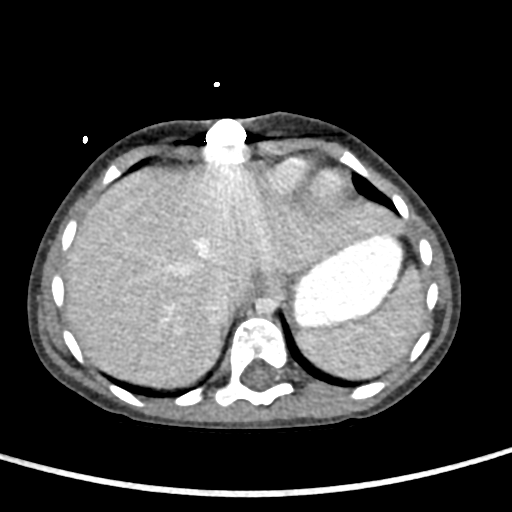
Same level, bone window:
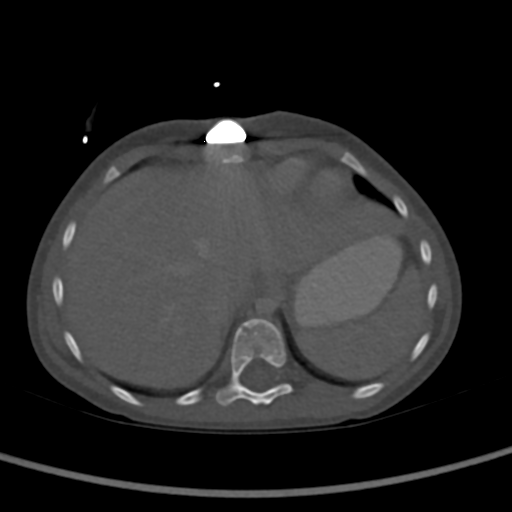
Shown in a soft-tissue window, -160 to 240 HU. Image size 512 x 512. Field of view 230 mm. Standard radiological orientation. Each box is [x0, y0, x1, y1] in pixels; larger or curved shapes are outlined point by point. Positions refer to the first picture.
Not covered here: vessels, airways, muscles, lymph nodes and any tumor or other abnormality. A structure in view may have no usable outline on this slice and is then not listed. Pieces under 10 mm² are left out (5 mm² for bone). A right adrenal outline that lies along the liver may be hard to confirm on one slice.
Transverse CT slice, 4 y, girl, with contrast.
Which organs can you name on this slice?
Liver, vertebral canal, esophagus, heart, stomach, spleen and left lung.
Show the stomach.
Outline 378,231 393,234 403,251 399,279 379,309 354,323 299,329 290,308 290,294 297,279 334,250; area 15.6 cm².
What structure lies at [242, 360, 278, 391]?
Vertebral canal.
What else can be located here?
- Liver: outline 226,165 246,166 259,171 273,190 286,196 310,198 332,205 369,202 391,213 403,226 401,229 375,229 353,237 296,271 263,271 257,274 249,298 223,325 216,359 189,383 153,387 101,369 85,353 66,318 65,271 74,236 82,220 103,193 140,170; area 84.9 cm²
- Esophagus: [256, 273, 285, 292]; area 1.0 cm²
- Heart: outline 294,154 311,156 336,168 347,170 354,197 344,201 330,202 309,195 285,193 274,187 266,177 265,168; area 6.1 cm²
- Spleen: outline 413,265 423,289 425,319 421,332 399,363 377,375 361,378 328,371 307,356 298,341 300,331 331,330 372,318 386,305; area 13.8 cm²
- Left lung: [354, 176, 385, 202]
- Bone: [52, 276, 63, 305]; [62, 221, 76, 249]; [64, 331, 82, 361]; [104, 166, 120, 183]; [110, 386, 142, 406]; [176, 389, 200, 405]; [204, 145, 245, 165]; outline 251,318 267,320 279,330 285,361 281,366 276,367 263,358 255,356 242,370 238,377 239,382 255,392 263,392 283,383 289,384 292,390 275,397 268,404 253,404 247,399 238,398 227,405 222,405 215,396 219,390 226,388 231,382 230,357 235,333 242,323; [340, 152, 367, 175]; [352, 382, 384, 399]; [393, 195, 408, 218]; [411, 333, 429, 360]; [419, 240, 431, 264]; [427, 284, 437, 308]
- Body surface (skin): outline 277,112 308,116 349,132 386,161 435,217 453,253 460,284 457,327 437,366 411,392 380,412 320,427 277,431 204,432 155,427 98,407 61,383 45,367 33,345 28,326 27,294 32,265 42,237 79,177 114,143 153,124 245,118